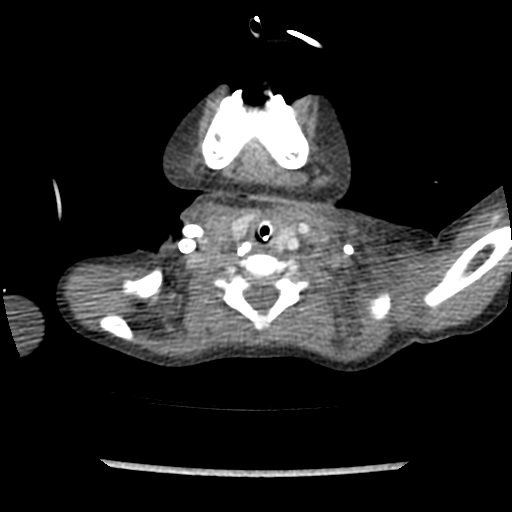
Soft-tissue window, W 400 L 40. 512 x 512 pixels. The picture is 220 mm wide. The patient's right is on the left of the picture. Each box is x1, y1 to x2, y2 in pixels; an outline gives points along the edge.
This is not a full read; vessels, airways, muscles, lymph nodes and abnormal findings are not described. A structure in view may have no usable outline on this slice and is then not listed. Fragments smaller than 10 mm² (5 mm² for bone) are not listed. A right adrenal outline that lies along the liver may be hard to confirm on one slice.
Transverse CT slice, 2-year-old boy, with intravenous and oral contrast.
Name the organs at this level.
Spinal canal and esophagus.
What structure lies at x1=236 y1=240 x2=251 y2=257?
Esophagus.
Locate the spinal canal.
Outline [256, 283, 269, 283, 273, 285, 277, 290, 277, 298, 270, 306, 256, 309, 251, 306, 244, 298, 242, 294, 243, 291, 248, 286].
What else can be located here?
- Bones: x1=101 y1=316 x2=131 y2=338; outline [155, 271, 158, 271, 160, 273, 161, 281, 157, 290, 154, 293, 149, 296, 143, 297, 134, 291, 125, 291, 127, 289, 125, 287, 125, 284, 128, 281, 134, 282]; outline [238, 90, 241, 106, 246, 112, 264, 112, 271, 100, 269, 93, 273, 97, 281, 96, 291, 107, 308, 145, 306, 160, 301, 166, 292, 169, 281, 166, 256, 137, 246, 142, 222, 168, 215, 169, 206, 163, 202, 151, 206, 134, 221, 101]; outline [238, 276, 248, 285, 242, 290, 241, 294, 243, 298, 259, 316, 263, 317, 268, 315, 269, 311, 281, 294, 281, 291, 276, 286, 276, 282, 283, 278, 287, 278, 294, 284, 298, 282, 305, 282, 306, 285, 299, 290, 298, 298, 295, 302, 283, 309, 270, 321, 267, 321, 265, 323, 266, 325, 265, 324, 258, 328, 250, 318, 226, 302, 224, 299, 226, 293, 225, 289, 215, 283, 217, 280, 223, 280, 228, 284]; outline [257, 254, 271, 256, 275, 258, 278, 262, 283, 262, 286, 264, 289, 262, 290, 263, 280, 270, 276, 269, 267, 275, 257, 275, 251, 272, 241, 263, 248, 257]; x1=372 y1=296 x2=389 y2=318; outline [504, 227, 509, 229, 510, 247, 493, 266, 477, 279, 437, 304, 430, 305, 426, 302, 426, 296, 442, 282, 447, 272, 470, 246, 490, 232]
- Skin surface: outline [237, 88, 244, 90, 244, 96, 255, 95, 266, 88, 277, 88, 297, 96, 317, 96, 326, 100, 343, 127, 349, 148, 349, 199, 363, 212, 417, 228, 434, 229, 448, 224, 486, 198, 499, 198, 510, 206, 510, 211, 507, 211, 511, 228, 510, 303, 492, 321, 475, 331, 409, 347, 376, 365, 355, 371, 331, 369, 288, 357, 239, 357, 181, 367, 158, 365, 97, 344, 69, 327, 54, 311, 54, 298, 62, 275, 73, 264, 87, 258, 152, 246, 176, 228, 184, 208, 184, 197, 166, 173, 166, 145, 178, 123, 199, 100, 215, 90, 234, 92]